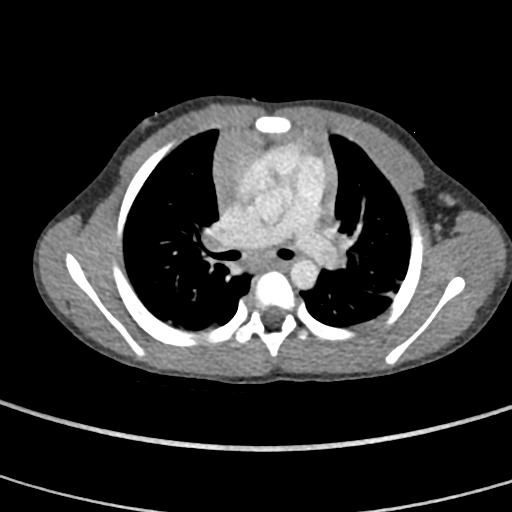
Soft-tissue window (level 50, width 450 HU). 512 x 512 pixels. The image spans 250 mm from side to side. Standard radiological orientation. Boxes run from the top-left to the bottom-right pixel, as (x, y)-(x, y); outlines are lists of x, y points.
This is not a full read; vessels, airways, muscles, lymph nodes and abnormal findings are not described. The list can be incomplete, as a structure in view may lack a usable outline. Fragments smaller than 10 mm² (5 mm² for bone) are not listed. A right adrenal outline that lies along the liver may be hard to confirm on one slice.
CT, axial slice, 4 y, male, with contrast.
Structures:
Spinal canal: (261, 306)-(282, 328)
Right lung: outline (212, 130) (216, 137) (209, 169) (217, 217) (207, 225) (192, 219) (190, 232) (178, 231) (189, 237) (199, 251) (197, 260) (207, 265) (207, 278) (217, 265) (221, 265) (227, 271) (223, 276) (226, 284) (245, 274) (249, 283) (247, 290) (237, 299) (235, 312) (224, 323) (214, 319) (202, 327) (193, 328) (187, 327) (181, 316) (163, 318) (148, 308) (126, 267) (124, 233) (130, 211) (150, 175) (185, 142) with a hole (179, 238) (182, 239) (179, 244) (157, 244) (159, 239) with a hole (177, 273) (180, 275) (180, 291) (175, 296) (173, 278) with a hole (193, 287) (198, 289) (196, 316) (189, 300)
Left lung: outline (334, 137) (354, 144) (390, 186) (401, 207) (409, 237) (405, 274) (401, 278) (395, 275) (388, 289) (379, 289) (372, 279) (368, 287) (361, 289) (366, 294) (387, 298) (387, 306) (368, 319) (344, 325) (317, 319) (308, 310) (303, 293) (316, 290) (322, 273) (343, 271) (347, 275) (352, 261) (359, 266) (361, 258) (369, 258) (355, 246) (364, 225) (381, 218) (364, 216) (368, 197) (358, 181) (355, 184) (360, 195) (359, 213) (355, 226) (348, 231) (341, 229) (342, 218) (336, 213) (340, 169) (332, 148)
Thymus: outline (234, 127) (247, 128) (257, 132) (263, 139) (264, 150) (261, 156) (247, 168) (232, 200) (224, 211) (220, 213) (214, 179) (214, 161) (220, 132); outline (312, 129) (320, 130) (325, 135) (335, 167) (336, 187) (333, 216) (331, 223) (327, 223) (322, 218) (322, 210) (326, 193) (326, 172) (324, 155) (322, 151) (312, 141) (305, 138) (302, 135) (303, 131)
Esophagus: (258, 257)-(290, 270)
Bones: outline (67, 254) (73, 256) (79, 264) (86, 280) (95, 292) (102, 305) (124, 327) (131, 338) (142, 349) (142, 355) (139, 355) (134, 351) (126, 339) (105, 316) (94, 301) (74, 281) (66, 265); outline (115, 266) (121, 272) (135, 296) (148, 312) (167, 326) (193, 335) (192, 339) (195, 343) (187, 346) (164, 343) (153, 337) (142, 328) (133, 318) (123, 302) (114, 277) (113, 269); outline (169, 144) (171, 145) (148, 174) (133, 198) (125, 215) (121, 231) (118, 234) (118, 220) (120, 210) (124, 196) (131, 181) (142, 165) (153, 154); outline (241, 300) (247, 310) (247, 314) (245, 319) (238, 326) (239, 329) (250, 321) (251, 316) (255, 311) (259, 314) (264, 334) (281, 332) (286, 316) (292, 316) (295, 326) (282, 340) (275, 355) (271, 354) (261, 337) (254, 331) (251, 333) (249, 339) (244, 342) (240, 342) (236, 339) (236, 329) (227, 339) (222, 341) (212, 342) (208, 340) (207, 337) (212, 331) (225, 325) (233, 318) (238, 310); (256, 117)-(289, 133); (256, 271)-(294, 308); outline (302, 303) (307, 313) (316, 321) (329, 327) (345, 330) (352, 334) (346, 338) (334, 340) (321, 338) (316, 335) (298, 315) (298, 308); outline (455, 277) (460, 277) (464, 281) (463, 289) (459, 293) (450, 298) (438, 310) (426, 327) (407, 346) (393, 363) (388, 363) (386, 361) (386, 357) (392, 350) (406, 341) (422, 326) (435, 309) (447, 285); outline (415, 227) (421, 237) (422, 245) (422, 259) (419, 277) (414, 292) (403, 311) (394, 321) (388, 323) (388, 320) (393, 310) (392, 306) (394, 298) (399, 291) (408, 272) (412, 254) (414, 237) (413, 230)
Skin surface: outline (204, 96) (237, 96) (276, 102) (335, 100) (363, 106) (390, 118) (510, 231) (510, 292) (485, 325) (456, 350) (414, 369) (367, 379) (325, 383) (284, 381) (261, 385) (218, 383) (150, 373) (91, 348) (58, 320) (38, 291) (34, 278) (34, 251) (38, 239) (56, 214) (99, 173) (135, 126) (166, 108)